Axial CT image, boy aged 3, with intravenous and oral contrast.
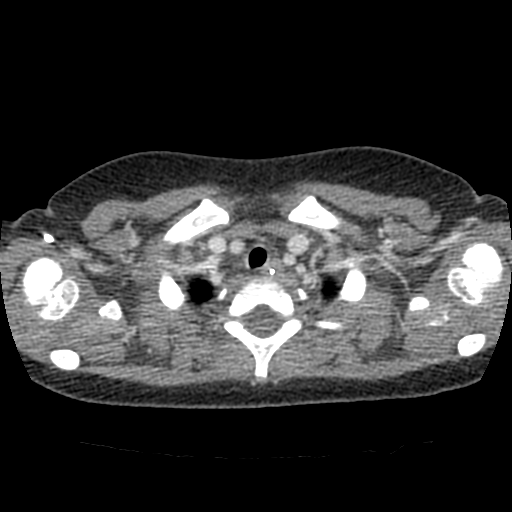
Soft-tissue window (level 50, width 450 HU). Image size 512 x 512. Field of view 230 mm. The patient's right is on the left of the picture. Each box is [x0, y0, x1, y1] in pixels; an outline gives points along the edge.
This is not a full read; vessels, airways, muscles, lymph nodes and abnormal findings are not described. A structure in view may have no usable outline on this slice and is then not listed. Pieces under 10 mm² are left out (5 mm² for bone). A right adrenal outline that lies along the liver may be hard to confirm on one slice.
Structures:
- Vertebral canal: [244, 309, 280, 335]
- Right lung: [195, 286, 206, 296]
- Esophagus: [262, 262, 283, 278]
- Bone: [23, 258, 78, 320]; [50, 349, 79, 369]; [99, 300, 121, 320]; [159, 277, 183, 309]; outline 205,198 227,212 227,223 212,226 204,232 193,236 186,242 179,241 171,243 164,239 167,232 184,216 193,211; [216, 290, 225, 301]; outline 291,319 298,320 301,325 300,328 271,355 267,363 265,377 257,376 255,374 256,362 254,355 238,338 233,336 224,327 224,324 228,321 238,321 243,328 252,335 259,338 267,338 272,336 285,322; [229, 280, 293, 316]; outline 308,196 313,196 323,208 331,213 338,220 339,223 335,227 321,229 318,227 290,220 288,216 291,211; [300, 291, 305, 297]; [318, 321, 340, 328]; [340, 268, 365, 301]; [410, 296, 429, 310]; [448, 243, 502, 305]; [458, 334, 484, 355]
- Body surface (skin): outline 347,146 386,148 423,159 493,196 510,211 511,282 507,300 510,304 487,363 471,383 413,398 261,408 189,409 81,401 46,388 32,376 1,304 4,300 0,277 1,223 43,204 85,172 137,152 178,151 259,158